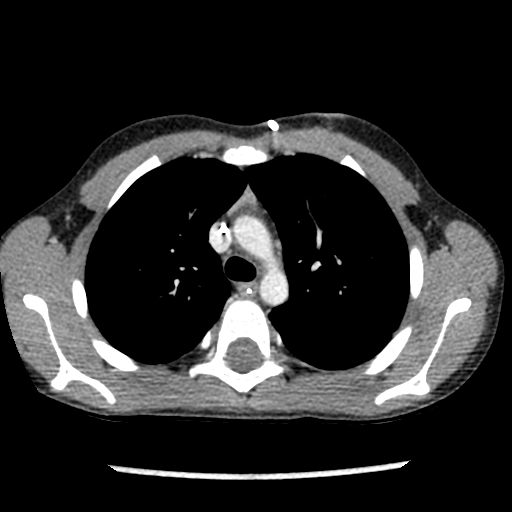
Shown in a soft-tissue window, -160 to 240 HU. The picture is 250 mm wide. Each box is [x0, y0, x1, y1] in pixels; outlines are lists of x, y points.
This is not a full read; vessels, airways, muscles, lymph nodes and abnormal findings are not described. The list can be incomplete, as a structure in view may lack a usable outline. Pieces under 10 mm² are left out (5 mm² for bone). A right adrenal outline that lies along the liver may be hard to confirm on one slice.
CT, axial slice, 6 y, male, IV and oral contrast given.
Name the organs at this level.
Right lung, spinal canal, esophagus and left lung.
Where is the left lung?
Outline 298,154 318,156 344,166 370,184 395,219 407,250 409,287 397,326 375,354 341,369 319,367 293,353 270,318 275,308 290,301 284,246 270,212 250,183 243,179 251,166 with a hole 305,195 314,217 324,229 319,251 315,248 313,223 305,210 with a hole 315,259 322,266 310,273 309,266; about 55.5 cm² on this slice.
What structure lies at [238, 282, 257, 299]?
Esophagus.
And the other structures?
- Right lung: outline 182,158 216,160 234,166 241,173 243,190 207,230 207,243 219,259 220,271 229,283 229,294 217,318 190,349 170,361 147,363 115,347 96,324 88,304 86,266 102,221 126,191 145,174 with a hole 192,188 190,208 198,210 188,221 187,195 with a hole 175,277 180,279 176,297 173,300 164,296 158,300 161,293 173,287; about 52.9 cm² on this slice
- Spinal canal: [226, 338, 261, 373]
- Skeleton: outline 26,294 37,296 45,302 48,310 48,318 51,331 57,346 66,360 82,374 103,384 113,395 115,400 114,402 110,403 92,385 80,379 69,380 62,389 56,389 53,387 51,382 58,374 60,367 59,358 52,344 48,327 41,314 25,305 23,297; [72, 281, 86, 316]; outline 95,341 102,341 126,356 135,368 132,370 124,371 109,363 98,353 93,344; outline 154,156 156,156 160,162 159,165 153,167 136,178 110,205 109,202 112,196 128,175 144,162; outline 246,300 257,305 264,315 269,333 270,351 265,355 254,340 247,336 240,336 228,344 222,357 224,365 236,373 246,374 259,369 266,362 272,362 280,368 280,371 258,382 247,391 238,391 215,375 199,372 191,376 191,369 210,362 215,356 218,335 228,308 234,302; [202, 333, 210, 347]; [224, 146, 266, 164]; [341, 155, 363, 174]; outline 407,328 410,330 408,338 404,346 393,361 382,370 374,374 368,373 368,370 384,348 401,331; outline 464,297 471,302 469,307 466,311 458,312 451,318 445,327 442,340 427,369 425,380 429,390 421,395 413,393 400,394 388,398 377,404 375,400 381,393 402,384 420,371 437,343 443,327 448,306 453,301; [410, 249, 423, 296]
- Outer skin contour: outline 308,112 348,114 384,130 408,152 429,182 476,220 495,242 505,269 501,310 491,345 469,378 437,403 398,419 367,424 341,424 318,419 245,422 152,416 102,417 74,411 48,398 38,388 22,359 1,302 1,231 61,188 106,138 135,122 164,115 191,114 244,124